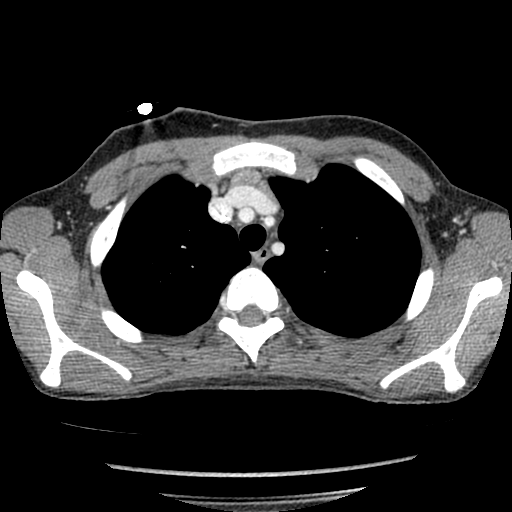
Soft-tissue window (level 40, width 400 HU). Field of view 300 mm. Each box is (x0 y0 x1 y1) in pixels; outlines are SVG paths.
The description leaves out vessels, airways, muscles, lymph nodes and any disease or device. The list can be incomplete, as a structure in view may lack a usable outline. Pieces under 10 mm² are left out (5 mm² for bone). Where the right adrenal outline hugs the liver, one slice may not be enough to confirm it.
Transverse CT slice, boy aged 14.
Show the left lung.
Outline M331 164L354 170L391 197L409 219L419 244V267L405 308L384 327L364 335H341L305 321L264 270V265L271 258L286 251V244L278 234L285 210L272 188V181L285 178L311 184Z.
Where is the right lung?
Outline M170 176L195 188L206 189L209 192L207 214L215 222L231 227L249 254V262L227 281L210 315L192 329L177 334L145 331L125 319L112 303L102 278V266L124 218L147 190Z.
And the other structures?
Spinal canal: (238 305 265 326)
Esophagus: (253 247 270 262)
Skeleton: outline M24 270L42 279L48 285L52 296L54 317L59 328L74 343L126 368L130 373L129 379H125L107 363L80 350H69L62 356L59 362L60 380L56 386L48 385L41 379L40 376L49 363L51 343L37 300L27 294L17 283L16 277Z; outline M120 203L123 204V210L115 234V238L102 259L98 263L94 264L91 258V243L94 234L105 219Z; outline M105 311H111L117 314L133 326L138 331L140 338L139 341L132 342L124 340L111 331L102 317V314Z; (213 142 295 175); outline M225 317L234 319L240 326L246 327H254L265 323L269 318L277 317L282 321L283 327L269 336L261 344L254 361L230 335L219 328V322Z; (227 268 278 311); outline M359 159H366L383 170L395 183L401 192L403 196V201H400L395 198L375 181L365 175L356 165V161Z; outline M493 277L501 280L502 288L496 296L484 298L476 305L456 344L454 363L457 371L464 379V383L460 387L455 390L446 389L444 370L434 360L426 361L406 371L385 387L381 385L382 380L391 372L444 344L460 324L465 313L469 293L474 285Z; outline M428 270L432 272L433 278L429 297L420 312L410 319L408 318V309L416 286V282L419 276Z
Outer skin contour: outline M177 108H194L252 120L331 114L376 120L410 138L456 185L503 208L510 215V300L491 355L473 388L454 401L432 404L380 403L317 390L204 389L103 401L61 399L44 393L33 381L20 355L1 299V216L21 198L70 175L115 130L138 117Z